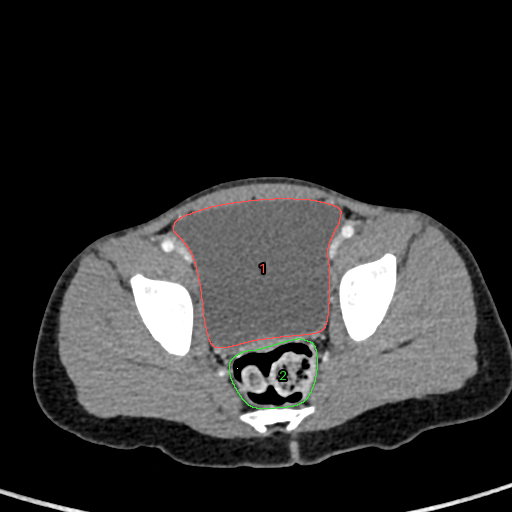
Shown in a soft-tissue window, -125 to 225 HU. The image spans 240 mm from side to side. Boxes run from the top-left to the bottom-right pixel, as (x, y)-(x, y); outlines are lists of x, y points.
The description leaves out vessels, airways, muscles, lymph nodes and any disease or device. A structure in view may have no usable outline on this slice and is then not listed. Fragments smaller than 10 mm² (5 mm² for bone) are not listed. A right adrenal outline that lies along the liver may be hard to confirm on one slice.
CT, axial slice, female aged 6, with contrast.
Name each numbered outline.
1: urinary bladder
2: rectum
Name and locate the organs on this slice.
Urinary bladder at outline (274, 198) (316, 200) (337, 206) (341, 211) (327, 249) (329, 303) (325, 327) (311, 334) (214, 347) (206, 332) (195, 263) (186, 245) (173, 231) (174, 222) (186, 214) (211, 206). The rectum is at outline (297, 338) (312, 342) (316, 349) (316, 376) (308, 397) (297, 405) (287, 407) (256, 408) (248, 405) (230, 378) (230, 360) (243, 351). Skeleton: outline (137, 274) (152, 280) (179, 284) (187, 291) (192, 305) (192, 330) (189, 348) (183, 355) (170, 353) (165, 349) (144, 323) (131, 285) (131, 279); outline (309, 407) (312, 407) (313, 411) (306, 415) (292, 429) (287, 428) (290, 422) (288, 420) (285, 420) (265, 424) (265, 430) (261, 432) (241, 418) (241, 416) (245, 414) (250, 414) (259, 410) (301, 410); outline (387, 253) (395, 257) (396, 271) (396, 281) (390, 302) (375, 330) (366, 338) (355, 340) (350, 336) (342, 316) (339, 297) (341, 280) (352, 268) (376, 261). The outer skin contour is at outline (265, 176) (306, 180) (366, 202) (416, 210) (457, 235) (473, 255) (497, 310) (510, 330) (510, 400) (483, 417) (430, 431) (399, 447) (356, 451) (311, 465) (275, 471) (217, 471) (193, 467) (150, 449) (114, 449) (97, 445) (55, 424) (38, 403) (32, 371) (46, 305) (69, 263) (97, 239) (148, 220) (201, 190) (231, 180).